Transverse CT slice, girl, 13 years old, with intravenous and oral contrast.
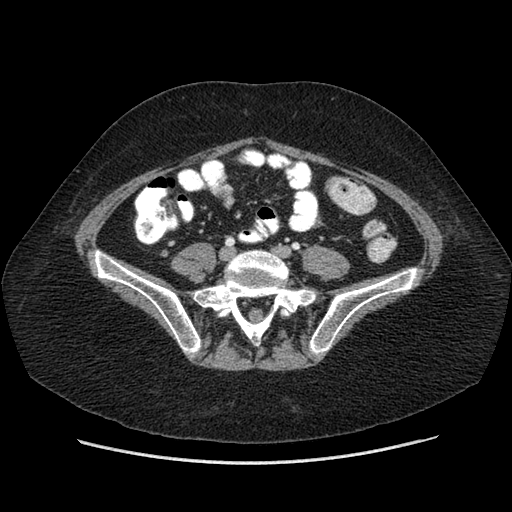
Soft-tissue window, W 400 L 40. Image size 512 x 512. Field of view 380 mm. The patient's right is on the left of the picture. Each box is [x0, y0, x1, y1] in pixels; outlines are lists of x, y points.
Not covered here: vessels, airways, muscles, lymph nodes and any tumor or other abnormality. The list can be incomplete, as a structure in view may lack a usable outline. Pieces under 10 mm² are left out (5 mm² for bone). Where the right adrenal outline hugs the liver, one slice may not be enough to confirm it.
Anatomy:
| Organ or tissue | Where |
|---|---|
| Small intestine | outline 213,159 219,160 224,165 224,181 229,185 233,196 232,201 228,204 224,204 217,196 206,189 197,191 189,191 185,189 178,178 178,174 182,170 191,169 198,171 204,162; [234, 210, 241, 219]; outline 245,148 252,148 265,155 272,153 282,154 293,161 301,160 305,162 311,173 309,188 321,202 323,216 321,224 304,232 296,232 289,229 287,221 293,212 295,193 288,182 285,171 282,168 274,169 267,164 260,167 237,164 237,156; outline 264,204 272,206 277,211 280,220 280,226 278,230 258,243 241,243 236,238 237,234 240,230 248,229 253,225 255,218 255,210 |
| Large intestine | outline 163,174 174,175 179,188 191,200 193,214 191,220 185,225 155,242 146,243 134,231 134,221 137,215 136,198 141,188 148,181; outline 333,175 351,176 366,183 376,198 373,207 367,212 353,214 344,211 336,205 328,196 325,187 326,180; outline 373,221 377,221 385,225 388,231 394,235 397,240 397,246 395,250 383,262 375,262 372,260 368,253 364,239 365,229 369,223 |
| Skeleton | outline 97,251 105,254 132,273 172,292 178,299 197,334 199,347 195,351 185,351 178,343 174,332 156,305 137,289 115,279 100,277 95,261; outline 229,280 249,288 274,286 278,289 295,292 305,290 311,292 314,298 306,304 300,303 290,313 285,314 279,306 274,310 276,293 238,296 235,299 236,306 241,316 251,324 258,324 273,313 268,326 259,338 259,344 254,345 231,310 224,315 220,315 222,308 216,310 210,305 203,306 194,298 194,292 220,285 225,286; outline 255,251 275,255 287,269 286,277 282,279 278,276 272,275 268,271 261,269 259,267 240,267 239,271 237,272 228,268 230,263 236,257 241,254 248,255 249,254 247,252; outline 414,268 415,276 408,289 400,289 391,293 383,292 381,295 364,303 342,324 331,340 330,347 317,352 311,348 310,342 312,337 337,295 376,284 398,273 407,272 |
| Outer skin contour | outline 208,81 247,84 319,82 338,86 383,106 427,143 511,259 510,292 499,332 481,375 470,387 422,413 359,433 277,445 226,445 208,440 167,439 129,429 77,407 32,377 18,349 1,292 1,275 12,252 63,181 115,121 136,105 165,90 |